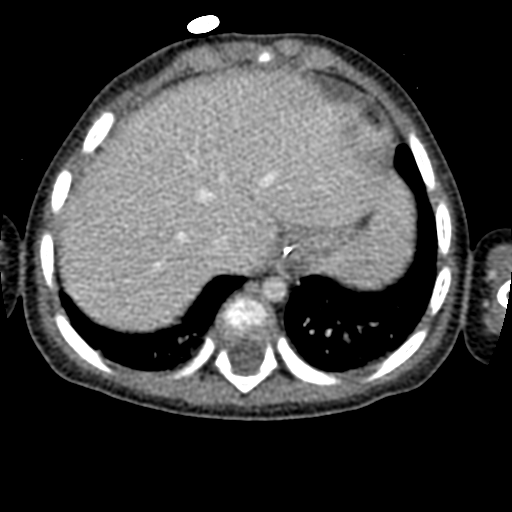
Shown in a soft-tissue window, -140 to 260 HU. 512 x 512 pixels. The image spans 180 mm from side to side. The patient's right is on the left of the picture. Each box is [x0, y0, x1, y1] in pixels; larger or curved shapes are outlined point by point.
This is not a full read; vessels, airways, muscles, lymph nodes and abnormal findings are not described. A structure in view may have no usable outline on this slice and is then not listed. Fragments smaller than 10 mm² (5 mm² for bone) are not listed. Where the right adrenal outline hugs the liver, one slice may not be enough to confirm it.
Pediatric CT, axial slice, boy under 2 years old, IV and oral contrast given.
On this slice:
| Structure | Location |
|---|---|
| Spinal canal | outline 243,335 251,336 261,341 263,344 264,351 263,359 257,369 247,374 241,373 233,369 226,356 226,348 228,344 235,338 |
| Right lung | outline 221,276 239,278 241,281 224,297 204,329 175,333 175,340 180,346 185,345 186,351 175,363 159,369 133,367 108,357 102,349 91,345 77,330 64,303 64,297 67,297 92,324 133,340 138,336 154,335 184,327 186,317 205,288 |
| Left lung | outline 403,144 413,156 435,221 436,274 427,306 403,342 377,359 345,371 317,368 307,362 290,341 284,328 284,307 292,290 307,276 325,276 358,291 377,291 404,274 414,256 417,210 414,196 394,163 396,149 |
| Heart | outline 341,100 351,102 363,109 382,122 389,130 392,138 392,156 389,165 386,168 379,165 354,136 349,118 340,102 |
| Esophagus | outline 284,232 292,232 300,235 305,240 307,247 303,255 295,262 284,267 276,268 270,265 269,256 275,240 280,234 |
| Liver | outline 260,64 286,64 300,68 333,98 345,115 352,137 385,174 385,187 376,205 363,218 344,225 314,226 281,221 259,269 250,273 214,273 183,312 163,327 123,329 92,318 64,287 55,237 58,214 89,160 122,119 172,86 208,72 |
| Spleen | outline 391,171 406,184 414,201 413,251 407,267 395,280 376,289 360,289 342,281 333,271 326,255 330,250 347,243 363,228 386,191 |
| Stomach | [308, 226, 354, 251] |
| Bones | [40, 234, 53, 285]; [52, 171, 71, 211]; outline 59,315 66,320 78,336 97,354 101,362 109,371 100,369 90,363 83,358 68,343 60,331 56,321 56,318; [84, 113, 113, 151]; outline 208,338 213,344 213,349 208,357 192,372 184,375 181,374 177,377 181,372 190,366 199,355; outline 268,346 271,348 276,365 259,382 245,392 240,390 231,382 216,365 216,360 219,354 222,351 224,351 230,364 230,371 234,375 246,377 254,376 260,371 260,367 264,360; outline 239,300 243,300 246,303 249,301 255,301 261,304 267,314 263,321 260,324 248,324 245,321 243,321 240,324 241,328 236,325 234,326 230,323 226,317 226,313 232,305; outline 280,338 283,338 285,340 289,348 301,361 312,369 333,378 335,382 330,384 317,384 305,381 293,373 288,367 278,349 278,341; outline 421,331 423,331 425,335 418,347 411,355 388,372 378,377 370,379 392,354 398,350 412,336; [410, 134, 434, 188]; [431, 268, 450, 312]; [436, 203, 450, 253]; [497, 281, 509, 306] |
| Skin surface | outline 235,31 300,32 337,40 374,61 409,95 453,176 467,215 471,243 474,245 490,231 510,231 511,284 507,305 510,312 490,346 492,351 486,363 469,352 460,333 447,360 425,381 357,409 317,417 265,421 184,416 123,401 64,378 49,365 35,345 25,325 22,299 16,301 14,309 1,302 1,223 13,221 19,234 25,234 30,203 47,167 98,92 118,74 173,41 184,42 210,32 |